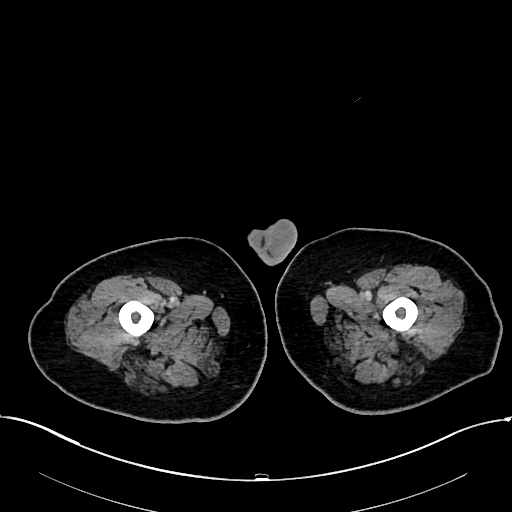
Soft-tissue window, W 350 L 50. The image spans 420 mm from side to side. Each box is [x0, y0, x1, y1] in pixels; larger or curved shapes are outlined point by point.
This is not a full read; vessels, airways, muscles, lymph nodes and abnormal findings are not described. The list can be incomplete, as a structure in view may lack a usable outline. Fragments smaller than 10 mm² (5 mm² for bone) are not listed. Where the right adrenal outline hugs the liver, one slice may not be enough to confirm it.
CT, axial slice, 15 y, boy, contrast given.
Anatomy:
- Gonads (testes): [248, 229, 262, 247]; [266, 219, 295, 259]
- Bones: [118, 301, 153, 335]; [382, 297, 417, 330]
- Skin surface: outline 179,236 200,238 224,250 247,275 261,301 269,327 267,352 257,382 247,398 231,412 210,421 154,423 87,405 47,379 30,352 28,331 34,315 56,287 79,266 103,254 142,242; outline 280,220 293,225 301,244 347,228 384,228 416,234 454,250 487,285 501,321 501,338 492,367 484,375 435,399 394,413 362,415 329,401 296,369 280,340 274,322 274,298 282,267 265,262 248,246 245,238 253,227 259,230